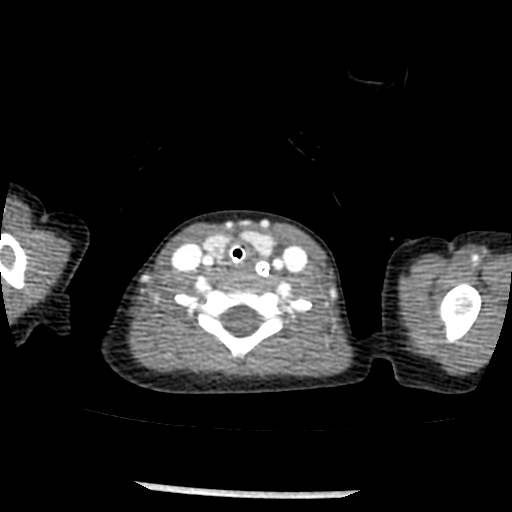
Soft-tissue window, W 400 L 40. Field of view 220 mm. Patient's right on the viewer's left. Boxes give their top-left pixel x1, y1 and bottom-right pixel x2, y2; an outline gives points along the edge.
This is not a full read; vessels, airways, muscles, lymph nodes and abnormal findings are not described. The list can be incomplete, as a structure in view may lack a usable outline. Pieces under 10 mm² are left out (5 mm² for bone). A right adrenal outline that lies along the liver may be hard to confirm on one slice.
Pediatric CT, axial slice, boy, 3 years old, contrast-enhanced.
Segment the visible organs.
- Spinal canal: x1=225 y1=306 x2=256 y2=333
- Esophagus: x1=248 y1=255 x2=270 y2=276
- Bones: x1=0 y1=234 x2=26 y2=288; outline [200, 278, 205, 281, 211, 291, 218, 291, 226, 295, 237, 292, 249, 292, 258, 297, 268, 292, 276, 295, 278, 298, 276, 306, 280, 313, 275, 316, 280, 320, 281, 327, 245, 353, 233, 355, 231, 350, 217, 336, 199, 324, 198, 316, 205, 312, 199, 305, 189, 311, 188, 305, 179, 303, 175, 299, 178, 294, 184, 294, 195, 298, 197, 304, 203, 305, 207, 301, 206, 294, 208, 291, 201, 291, 196, 286] with a hole [240, 302, 253, 307, 266, 319, 254, 334, 246, 338, 233, 337, 212, 317]; x1=278 y1=283 x2=289 y2=297; x1=287 y1=299 x2=311 y2=312; x1=441 y1=284 x2=480 y2=341
- Skin surface: outline [16, 191, 28, 192, 48, 206, 76, 216, 87, 230, 87, 248, 71, 285, 70, 320, 60, 330, 20, 334, 11, 325, 1, 305, 4, 301, 0, 282, 1, 207]; outline [224, 210, 276, 214, 303, 225, 317, 235, 335, 261, 349, 316, 362, 332, 370, 332, 378, 322, 386, 266, 403, 242, 417, 237, 445, 237, 480, 230, 510, 233, 511, 281, 507, 300, 510, 305, 480, 376, 469, 388, 456, 393, 410, 387, 383, 366, 375, 367, 362, 378, 344, 385, 261, 393, 170, 393, 126, 380, 108, 364, 102, 350, 105, 329, 126, 286, 160, 242, 176, 227, 196, 216]